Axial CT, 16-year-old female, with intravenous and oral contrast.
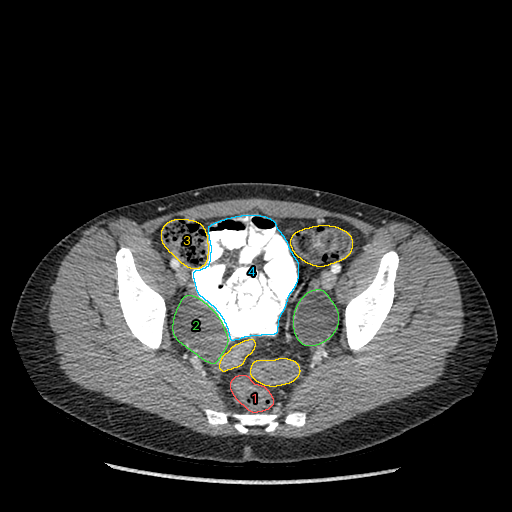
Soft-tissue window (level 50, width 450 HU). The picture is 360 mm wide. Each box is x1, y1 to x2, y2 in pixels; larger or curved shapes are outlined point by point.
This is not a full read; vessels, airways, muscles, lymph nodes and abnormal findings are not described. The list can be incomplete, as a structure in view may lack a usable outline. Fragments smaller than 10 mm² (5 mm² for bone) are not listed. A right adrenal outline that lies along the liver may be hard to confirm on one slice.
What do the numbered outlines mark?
1: rectum
2: gonads (ovaries)
3: large intestine
4: small intestine
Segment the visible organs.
Small intestine: outline [241, 215, 265, 216, 275, 222, 298, 262, 298, 278, 279, 317, 276, 333, 231, 340, 220, 314, 198, 294, 193, 272, 207, 266, 210, 260, 208, 226]
Large intestine: outline [174, 219, 193, 220, 200, 223, 205, 229, 208, 243, 208, 254, 205, 264, 201, 267, 187, 267, 169, 252, 162, 243, 161, 230, 167, 222]; outline [248, 339, 253, 339, 255, 342, 255, 346, 252, 352, 245, 358, 241, 365, 222, 371, 219, 368, 219, 363, 222, 356, 235, 344]; outline [278, 358, 287, 358, 295, 361, 298, 364, 300, 371, 298, 376, 293, 381, 281, 385, 269, 386, 256, 381, 251, 376, 250, 368, 254, 361, 274, 360]; outline [318, 225, 335, 226, 346, 231, 351, 236, 352, 248, 345, 258, 328, 265, 316, 266, 305, 262, 294, 253, 290, 245, 292, 235, 304, 228]
Rectum: outline [238, 375, 246, 375, 255, 384, 264, 386, 271, 394, 273, 398, 273, 404, 268, 409, 262, 411, 252, 412, 248, 410, 235, 398, 230, 389, 231, 380]
Gonads (ovaries): outline [186, 295, 195, 296, 206, 303, 223, 324, 228, 341, 224, 351, 215, 363, 210, 363, 199, 357, 179, 342, 173, 334, 174, 314, 181, 299]; outline [315, 289, 323, 290, 335, 305, 338, 312, 338, 324, 333, 334, 325, 341, 316, 345, 304, 345, 297, 339, 294, 333, 293, 315, 300, 299, 307, 292]
Skeleton: outline [122, 248, 128, 248, 131, 251, 138, 273, 162, 297, 165, 303, 161, 342, 155, 348, 146, 347, 132, 333, 120, 306, 116, 254]; outline [207, 409, 226, 414, 226, 422, 224, 424, 211, 424, 208, 420, 208, 415, 205, 411]; outline [234, 414, 274, 414, 276, 417, 272, 420, 278, 424, 272, 431, 269, 432, 266, 431, 266, 428, 269, 425, 268, 423, 252, 425, 243, 424, 242, 425, 247, 429, 247, 431, 243, 433, 235, 427, 235, 425, 239, 424, 241, 421, 235, 417]; outline [291, 413, 304, 414, 304, 424, 301, 426, 297, 426, 286, 423, 285, 420, 287, 416]; outline [388, 252, 394, 252, 398, 257, 391, 307, 380, 328, 366, 345, 362, 349, 352, 349, 348, 344, 346, 334, 346, 307, 351, 300, 369, 285, 377, 273, 380, 260]
Outer skin contour: outline [236, 182, 299, 186, 383, 208, 415, 221, 450, 248, 475, 276, 495, 323, 493, 349, 472, 390, 434, 418, 372, 447, 336, 457, 277, 464, 221, 463, 159, 453, 100, 431, 50, 403, 32, 379, 12, 330, 20, 296, 41, 260, 71, 232, 110, 210, 196, 188]